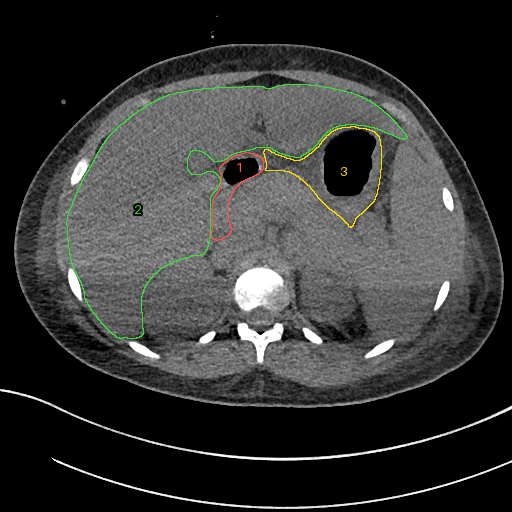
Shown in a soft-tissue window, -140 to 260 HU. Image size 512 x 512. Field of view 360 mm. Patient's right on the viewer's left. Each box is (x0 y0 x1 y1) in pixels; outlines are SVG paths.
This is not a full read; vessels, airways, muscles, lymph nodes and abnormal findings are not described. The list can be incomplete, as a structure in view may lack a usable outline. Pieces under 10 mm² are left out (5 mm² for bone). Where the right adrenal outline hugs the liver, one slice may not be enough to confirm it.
Axial CT, female, 15 years old.
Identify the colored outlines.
1: duodenum
2: liver
3: stomach
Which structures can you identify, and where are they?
| Structure | Location |
|---|---|
| Liver | outline M283 84L318 85L362 96L387 113L407 136L403 139L373 127L346 124L328 131L300 157L285 155L269 147H256L213 161L201 151H191L187 168L192 174L213 171L220 178L219 186L210 197L207 249L203 254L174 261L155 273L141 297L143 334L136 338L116 337L88 306L70 260L67 240L68 211L100 147L131 115L168 94L202 88H271Z; about 168.0 cm² on this slice |
| Right kidney | outline M196 257L206 261L217 275L225 279L226 295L221 315L211 328L196 336L161 339L152 337L146 328L144 317V297L148 286L169 266Z; about 26.3 cm² on this slice |
| Gallbladder | (189 151 209 172); about 1.8 cm² on this slice |
| Duodenum | outline M245 152L260 156L263 160V169L258 174L242 181L234 189L228 205V220L232 229L227 236L218 240L213 239L211 236L212 201L221 185L219 167L232 156Z; about 10.2 cm² on this slice |
| Pancreas | outline M269 172L297 178L349 230L388 234L387 252L361 281H348L318 264L295 227L283 217H272L251 230H238L232 225L230 205L237 188Z; about 38.4 cm² on this slice |
| Spinal canal | (247 306 273 330) |
| Stomach | outline M350 126L374 131L381 145L377 194L351 227L294 174L283 170H265L263 153L264 149H268L299 160L317 147L331 131Z; about 31.3 cm² on this slice |
| Left kidney | (300 267 349 326); about 10.8 cm² on this slice |
| Spleen | outline M404 142L416 148L435 178L442 203L455 223V252L425 321L408 332H376L366 323L359 292L369 272L390 249L394 159L397 148Z; about 54.6 cm² on this slice |
| Skeleton | outline M70 269L75 274L80 286V299L72 291L70 287L68 281V272Z; outline M82 160H84L87 164L86 169L80 179L73 184L71 182V176L78 163Z; outline M130 342H135L146 347L156 354L158 357H150L137 352L130 345Z; (141 98 149 104); (200 331 214 343); (234 268 289 312); outline M240 323L246 324L251 330L259 335L268 330H271L277 323L281 324L283 329L279 339L269 342L266 345L263 351V358L260 362L258 361L256 347L254 344L247 339L241 338L238 332V324Z; (303 328 321 343); outline M388 340L393 341V343L388 349L377 355L366 357V354L378 344Z; (385 103 405 120); outline M446 281L449 284L447 294L441 304L435 309L434 307L436 304L438 293L443 283Z; (442 188 453 210) |
| Outer skin contour | outline M217 44H301L349 54L400 80L429 109L455 145L477 187L495 233L503 267V294L495 324L480 348L462 365L422 387L367 403L339 407H231L157 393L101 373L69 353L44 328L22 292L14 262L18 215L38 169L62 137L118 85L157 62Z |